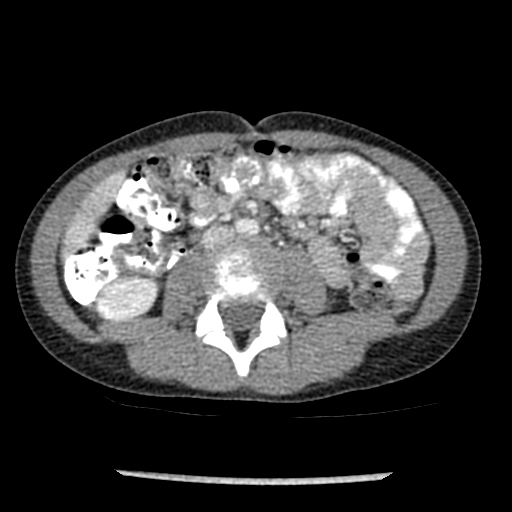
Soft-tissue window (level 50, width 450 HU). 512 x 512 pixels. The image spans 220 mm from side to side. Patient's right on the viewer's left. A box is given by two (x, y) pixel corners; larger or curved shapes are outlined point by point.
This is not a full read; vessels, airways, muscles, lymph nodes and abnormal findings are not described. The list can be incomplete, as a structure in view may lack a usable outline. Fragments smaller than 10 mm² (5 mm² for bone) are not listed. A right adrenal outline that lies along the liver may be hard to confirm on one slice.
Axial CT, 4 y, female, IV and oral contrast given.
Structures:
| Structure | Location |
|---|---|
| Liver | outline (122, 169) (125, 171) (125, 174) (117, 192) (87, 238) (75, 251) (67, 257) (63, 257) (63, 251) (61, 249) (62, 238) (81, 202) (100, 181) |
| Large intestine | outline (252, 141) (274, 142) (294, 149) (280, 155) (234, 155) (223, 163) (211, 184) (191, 191) (182, 203) (181, 246) (170, 270) (159, 275) (133, 272) (118, 276) (105, 283) (89, 305) (69, 293) (63, 277) (65, 264) (96, 231) (137, 164) (153, 158); (349, 274)-(408, 316) |
| Right kidney | (96, 276)-(157, 320) |
| Small intestine | outline (294, 151) (344, 152) (359, 156) (407, 191) (430, 239) (422, 271) (423, 291) (417, 299) (405, 300) (385, 277) (374, 271) (361, 273) (343, 287) (333, 287) (322, 277) (307, 249) (308, 240) (314, 234) (336, 240) (344, 246) (348, 263) (356, 266) (361, 261) (362, 241) (353, 227) (325, 227) (313, 215) (288, 215) (271, 203) (251, 196) (224, 211) (202, 229) (187, 222) (192, 211) (187, 206) (191, 195) (210, 187) (231, 159) (246, 155) (284, 157) |
| Bones | outline (218, 291) (224, 293) (223, 299) (219, 299) (216, 303) (224, 334) (240, 353) (244, 352) (260, 334) (260, 322) (269, 303) (275, 307) (283, 320) (286, 335) (279, 338) (280, 342) (277, 345) (260, 350) (252, 358) (248, 371) (244, 376) (238, 374) (233, 360) (227, 353) (214, 345) (205, 343) (203, 341) (204, 337) (196, 334) (198, 317) (212, 296); outline (234, 253) (237, 255) (241, 255) (239, 259) (240, 260) (235, 257) (228, 257) (227, 259) (231, 260) (231, 265) (228, 266) (228, 269) (230, 271) (223, 277) (226, 278) (228, 276) (234, 275) (238, 278) (242, 278) (249, 276) (253, 277) (252, 278) (258, 282) (255, 289) (252, 292) (244, 295) (240, 294) (236, 297) (233, 297) (229, 294) (227, 290) (219, 282) (221, 273) (217, 271) (219, 267) (217, 264) (224, 258) (224, 256) (230, 256) |
| Skin surface | outline (201, 111) (222, 111) (253, 119) (291, 111) (322, 114) (387, 137) (436, 168) (467, 206) (481, 252) (475, 305) (454, 346) (437, 362) (410, 377) (303, 403) (167, 398) (127, 393) (91, 381) (52, 356) (30, 329) (16, 290) (16, 253) (32, 209) (63, 172) (93, 150) (154, 122) |